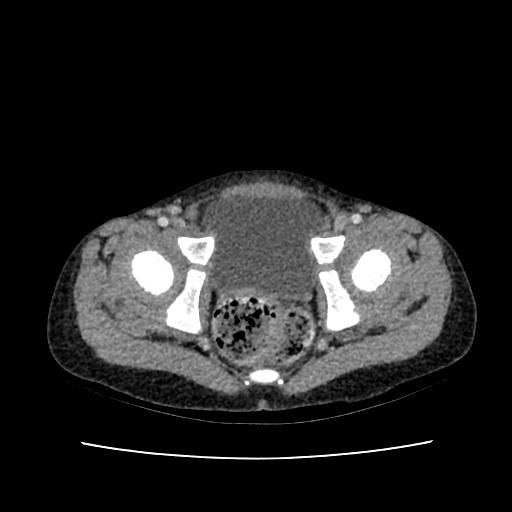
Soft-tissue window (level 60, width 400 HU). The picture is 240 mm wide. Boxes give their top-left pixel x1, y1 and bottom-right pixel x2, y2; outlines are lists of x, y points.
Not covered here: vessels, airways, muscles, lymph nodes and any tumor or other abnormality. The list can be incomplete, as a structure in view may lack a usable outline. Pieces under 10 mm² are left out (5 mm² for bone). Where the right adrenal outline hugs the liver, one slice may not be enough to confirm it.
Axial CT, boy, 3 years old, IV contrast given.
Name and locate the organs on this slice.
Urinary bladder: outline [252, 195, 296, 197, 311, 202, 317, 208, 321, 223, 307, 239, 313, 270, 313, 288, 309, 293, 286, 297, 247, 290, 219, 294, 213, 289, 210, 272, 216, 238, 206, 224, 205, 209, 217, 199]
Rectum: outline [235, 292, 296, 302, 308, 308, 315, 319, 315, 336, 306, 355, 298, 362, 282, 367, 248, 368, 229, 364, 212, 341, 210, 322, 218, 302]
Right proximal femur: x1=130 y1=249 x2=173 y2=294
Left proximal femur: x1=351 y1=249 x2=390 y2=291
Other bones: outline [191, 269, 205, 273, 198, 298, 200, 328, 194, 333, 170, 326, 166, 322, 168, 315, 167, 310, 183, 291, 186, 284, 187, 274]; x1=177 y1=236 x2=213 y2=264; x1=250 y1=370 x2=278 y2=382; x1=311 y1=236 x2=344 y2=263; outline [330, 270, 334, 270, 337, 273, 341, 286, 349, 295, 349, 298, 353, 303, 353, 310, 359, 316, 359, 320, 356, 323, 338, 330, 329, 329, 326, 324, 328, 307, 327, 298, 319, 277, 320, 272, 328, 272]
Skin surface: outline [253, 169, 277, 169, 308, 176, 346, 194, 411, 216, 436, 231, 457, 255, 473, 293, 476, 323, 466, 352, 437, 372, 371, 399, 259, 413, 218, 413, 155, 405, 66, 371, 50, 349, 47, 318, 59, 274, 78, 243, 101, 224, 198, 182, 229, 172]